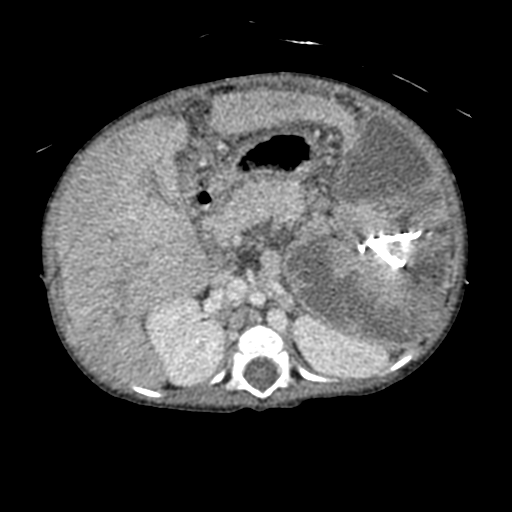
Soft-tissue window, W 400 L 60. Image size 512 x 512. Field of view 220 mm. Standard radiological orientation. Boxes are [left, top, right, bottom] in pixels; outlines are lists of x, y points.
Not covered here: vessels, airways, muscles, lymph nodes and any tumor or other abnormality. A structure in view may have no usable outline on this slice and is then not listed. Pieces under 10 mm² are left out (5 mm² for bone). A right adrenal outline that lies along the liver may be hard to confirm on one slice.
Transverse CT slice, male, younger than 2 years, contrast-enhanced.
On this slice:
Spinal canal: outline 256,359 269,360 275,367 277,373 276,378 271,384 262,391 253,386 245,378 245,373 248,364. Liver: outline 166,114 180,115 187,124 188,140 175,154 175,172 187,219 208,261 208,278 200,293 169,295 152,303 143,314 143,329 165,377 162,385 154,389 131,385 111,375 96,361 78,335 68,312 60,275 57,227 68,184 85,159 114,133; outline 240,90 297,91 328,99 352,113 357,123 356,139 343,153 343,130 335,124 317,119 295,119 240,135 221,135 209,125 211,103 218,94. The spleen is at outline 372,113 379,113 396,123 425,157 443,190 449,218 449,275 443,305 421,338 399,350 390,350 380,343 341,333 321,322 296,299 285,273 285,260 290,248 301,238 329,227 340,162 356,143 362,120. The stomach is at outline 283,130 304,131 317,141 322,153 318,169 298,178 253,179 237,186 225,198 219,197 210,177 220,163 256,138. The pancreas is at outline 276,179 295,182 306,201 305,212 291,229 282,226 274,231 269,226 272,218 268,217 235,232 231,246 226,249 211,233 202,229 202,219 221,212 232,194 239,188 252,182. The duodenum is at outline 198,178 206,180 212,186 214,191 214,199 213,203 209,207 198,211 192,211 188,202 188,194 193,188. Small intestine: outline 195,127 205,127 218,136 216,151 221,157 214,167 210,165 209,158 206,155 201,155 199,157 196,166 197,172 193,178 192,185 185,195 185,200 182,200 177,171 177,154 188,145 191,139 192,129. Right kidney: outline 179,295 195,298 200,308 200,319 203,322 214,320 224,331 224,352 214,372 204,381 185,386 175,385 170,380 145,324 146,315 153,306. Left kidney: outline 306,314 338,334 384,347 389,355 387,363 376,374 365,377 335,376 317,371 304,359 293,335 294,321. Bones: [133, 387, 159, 397]; [212, 372, 223, 382]; outline 258,325 269,328 281,338 281,350 286,352 289,364 289,379 286,385 284,387 278,386 264,397 257,396 247,389 227,386 233,378 234,355 240,351 238,346 240,337 247,330 with a hole 258,355 265,355 272,358 279,365 281,372 276,382 263,393 253,388 242,376 242,370 245,364 251,358; [299, 368, 328, 381]; [390, 355, 411, 370]. Skin surface: outline 277,71 326,76 362,88 410,117 442,151 461,193 469,248 466,286 450,329 434,352 414,371 383,389 362,395 323,398 275,409 200,412 142,405 108,393 91,381 66,351 46,300 40,265 40,232 46,204 58,178 75,153 95,133 121,114 155,96 201,82.